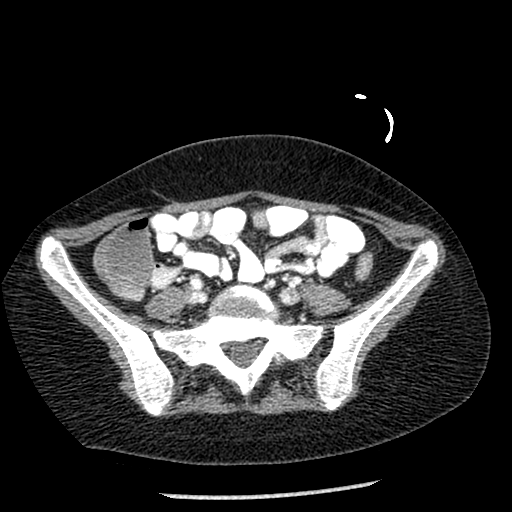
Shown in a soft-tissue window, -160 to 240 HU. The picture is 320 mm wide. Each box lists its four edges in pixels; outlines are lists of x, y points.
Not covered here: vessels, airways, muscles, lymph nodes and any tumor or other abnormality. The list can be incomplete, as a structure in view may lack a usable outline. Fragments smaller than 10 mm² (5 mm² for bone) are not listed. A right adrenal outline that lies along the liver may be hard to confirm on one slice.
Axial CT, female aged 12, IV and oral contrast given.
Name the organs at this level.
Small intestine and large intestine.
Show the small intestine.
Outline (269, 205) (347, 218) (362, 231) (366, 244) (359, 253) (349, 257) (343, 267) (325, 279) (315, 273) (282, 271) (254, 283) (245, 283) (237, 278) (240, 262) (237, 249) (205, 235) (185, 241) (194, 250) (225, 255) (231, 280) (223, 281) (185, 267) (166, 288) (147, 287) (155, 260) (172, 266) (182, 262) (173, 254) (158, 249) (149, 224) (150, 216) (177, 216) (201, 209) (215, 211) (238, 206) (247, 218) (241, 239) (262, 261) (271, 244) (303, 235) (312, 237) (315, 231) (315, 223) (310, 219) (282, 236) (264, 233) (252, 224) (251, 209).
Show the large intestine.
Outline (143, 216) (148, 219) (147, 229) (153, 257) (151, 272) (140, 299) (122, 299) (113, 294) (98, 277) (92, 264) (92, 256) (100, 241) (107, 234) (127, 221); left=354, top=250, right=373, bottom=281.
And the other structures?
- Bones: outline (49, 237) (61, 245) (72, 269) (97, 301) (120, 319) (139, 328) (149, 338) (172, 380) (170, 387) (163, 388) (165, 393) (170, 393) (158, 414) (151, 413) (144, 407) (136, 391) (130, 365) (117, 340) (42, 266) (41, 247) (43, 241); outline (237, 285) (255, 288) (271, 302) (274, 309) (272, 321) (276, 325) (322, 328) (320, 337) (304, 356) (290, 359) (278, 351) (277, 356) (273, 355) (245, 393) (214, 365) (204, 362) (190, 365) (174, 351) (162, 348) (153, 336) (155, 331) (190, 330) (206, 323) (210, 319) (210, 300) (225, 288) with a hole (256, 336) (266, 337) (268, 341) (253, 363) (244, 369) (228, 359) (219, 346) (224, 341) (241, 341); outline (428, 241) (432, 241) (436, 246) (436, 263) (366, 336) (356, 356) (350, 391) (342, 391) (341, 394) (345, 397) (335, 408) (329, 409) (318, 391) (323, 392) (325, 389) (318, 385) (316, 377) (320, 365) (333, 347) (335, 326) (354, 318) (377, 301) (402, 275) (418, 247)
- Skin surface: outline (243, 134) (286, 134) (330, 144) (379, 168) (431, 206) (459, 239) (485, 299) (491, 331) (485, 367) (464, 401) (444, 416) (398, 439) (336, 457) (280, 465) (190, 466) (90, 447) (63, 423) (32, 379) (10, 326) (1, 297) (1, 280) (32, 231) (56, 210) (159, 154) (201, 140)